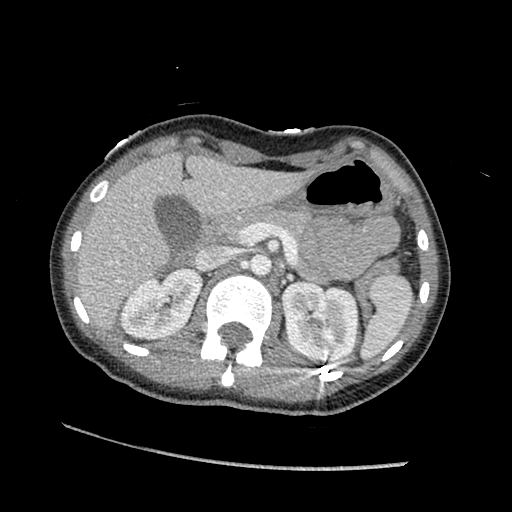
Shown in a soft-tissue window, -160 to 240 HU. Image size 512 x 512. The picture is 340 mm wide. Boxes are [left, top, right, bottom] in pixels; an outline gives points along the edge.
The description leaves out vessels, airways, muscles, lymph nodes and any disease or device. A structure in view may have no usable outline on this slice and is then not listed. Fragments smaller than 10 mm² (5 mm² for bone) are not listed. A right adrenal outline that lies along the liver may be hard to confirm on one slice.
Transverse CT slice, girl, 16 years old, IV contrast given.
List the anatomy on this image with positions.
- Spinal canal: outline 231,321 236,321 246,325 250,331 250,338 248,342 242,347 232,347 225,344 221,339 219,332 220,327 223,324
- Liver: outline 175,151 187,156 204,155 219,162 250,168 314,171 304,184 278,199 224,211 211,216 205,223 197,207 186,196 174,192 157,194 151,203 151,216 169,257 125,296 112,326 103,331 90,317 78,281 79,250 86,225 101,199 124,174 144,162
- Gallbladder: outline 164,194 177,195 184,198 198,212 203,224 203,232 198,242 190,248 176,254 172,254 168,249 160,234 153,213 155,200
- Spleen: outline 387,274 398,274 407,280 412,291 411,304 403,324 391,342 380,352 364,359 360,356 362,341 368,323 377,307 371,299 369,291 376,278
- Stomach: outline 356,157 369,162 385,179 393,196 393,206 390,211 347,215 306,210 292,203 306,183 317,174
- Pancreas: outline 274,210 311,213 312,217 299,238 298,246 295,238 288,230 278,224 270,222 260,222 248,225 238,231 233,237 228,236 225,233 226,228 239,218 254,213; outline 298,257 300,257 311,269 326,279 328,282 318,283 302,277 295,268 298,262
- Duodenum: outline 261,206 269,206 270,208 268,210 263,211 245,213 233,218 216,236 197,251 191,263 188,266 182,266 178,264 178,256 192,249 199,243 206,231 208,224 212,220 222,216
- Small intestine: outline 318,215 358,219 388,215 398,223 401,237 392,251 377,257 357,276 346,280 327,278 310,266 300,252 301,239 311,221
- Large intestine: outline 390,256 395,256 400,260 400,270 397,273 380,273 371,281 367,288 367,296 372,304 372,312 364,325 362,312 354,291 353,282 362,276 374,263
- Right kidney: outline 180,268 193,270 202,280 201,288 184,325 169,335 154,339 140,339 127,333 121,323 121,314 130,295 145,281 154,278 161,284 167,276
- Left kidney: outline 306,281 318,285 324,291 333,287 342,288 355,302 355,342 351,353 340,362 329,363 309,357 290,346 282,295 288,286
- Bones: [71, 231, 81, 251]; [74, 297, 89, 322]; outline 104,181 107,183 105,193 99,200 92,201 90,198 91,192 97,185; [124, 343, 148, 356]; outline 233,276 247,276 258,281 270,297 271,317 259,347 262,361 258,366 247,366 236,361 237,354 253,339 251,330 239,321 226,322 217,329 220,343 227,350 222,360 203,359 200,354 207,337 208,298 215,286; [221, 366, 233, 386]; [319, 371, 342, 382]; [382, 340, 402, 360]; [417, 230, 428, 250]; [419, 282, 429, 303]
- Skin surface: outline 190,113 222,116 263,130 360,126 384,136 405,155 421,179 437,214 449,257 450,279 447,302 435,335 419,362 400,381 359,405 322,417 263,413 225,405 177,405 147,397 120,383 71,344 60,324 50,285 50,248 62,211 79,185 118,143 151,124